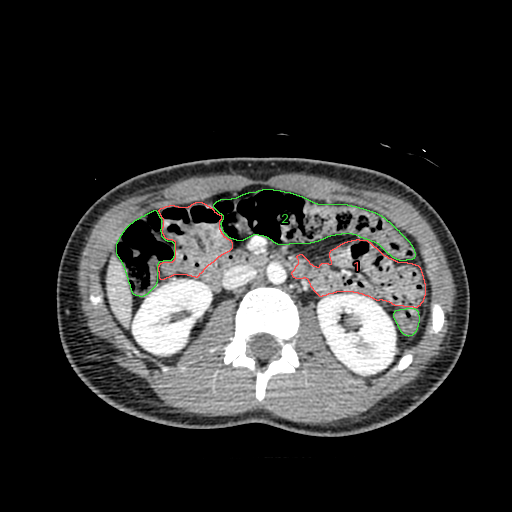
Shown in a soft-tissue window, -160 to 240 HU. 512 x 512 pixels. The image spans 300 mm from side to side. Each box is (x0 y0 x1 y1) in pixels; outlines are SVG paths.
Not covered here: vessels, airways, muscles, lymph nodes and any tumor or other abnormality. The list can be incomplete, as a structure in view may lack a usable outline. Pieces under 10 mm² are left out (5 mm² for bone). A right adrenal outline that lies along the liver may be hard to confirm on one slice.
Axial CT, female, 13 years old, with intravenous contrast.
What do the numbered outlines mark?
1: small intestine
2: large intestine
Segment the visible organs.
[{"structure": "liver", "location": ["(107 255 130 327)"]},
{"structure": "large intestine", "location": ["outline M153 210L157 211L162 221L161 235L174 243V256L171 260L158 263L156 285L147 294L139 296L131 291L124 267L116 254V243L130 223Z", "outline M262 189L290 192L318 204H347L375 212L410 242L415 256L406 260L396 259L377 243L351 233L331 235L310 243L289 244H277L257 234L243 240L228 237L220 224L223 216L213 204L220 199L235 198Z", "(393 308 419 336)"]},
{"structure": "right kidney", "location": ["outline M177 279L205 283L211 290L212 298L206 310L191 327L186 345L173 355L157 356L136 342L131 322L154 290Z"]},
{"structure": "small intestine", "location": ["outline M195 202H202L221 215L219 228L223 235L231 240L232 248L209 264L197 277L174 274L160 279L158 266L162 262H171L174 259L175 242L164 237L163 219L158 210L169 205L187 207Z", "outline M356 239L367 240L384 255L398 262L420 267L425 283V295L420 305H394L352 291H337L319 296L306 278L292 276L291 272L298 263L297 255L302 254L317 267L321 263L330 264V250Z"]},
{"structure": "duodenum", "location": ["outline M237 249L244 250L254 256H259L269 251H272L276 254H284L290 252L294 255L297 262L291 270L281 260L275 257L270 258L267 264L261 268L246 262L234 264L221 275V289L218 292H215L206 282L200 279V276L220 257Z"]},
{"structure": "left kidney", "location": ["outline M340 293L357 294L371 299L392 321L396 336L395 355L383 371L374 375H359L346 367L328 345L318 321L316 306L321 299Z"]},
{"structure": "bones", "location": ["outline M260 287L276 288L287 294L296 307L299 320L297 331L291 337L281 340L285 345L292 344L299 364L292 372L272 375L267 381L265 395L261 400L255 395L257 374L265 372L273 361L282 356V345L278 339L263 331L249 336L245 354L254 361L253 369L224 362L225 348L235 334L236 313L248 296Z", "(396 354 411 369)", "(432 304 443 332)"]},
{"structure": "skin surface", "location": ["outline M244 156L260 159L311 158L378 170L410 186L446 224L461 253L469 283L467 336L461 354L445 380L404 417L382 427L335 436L306 434L294 428L273 427L259 422L219 428L173 427L114 408L93 393L70 366L58 334L56 283L64 247L82 215L111 188L143 172L193 160Z"]}]